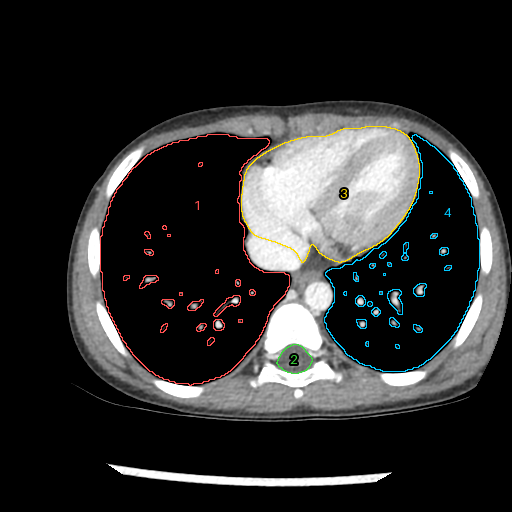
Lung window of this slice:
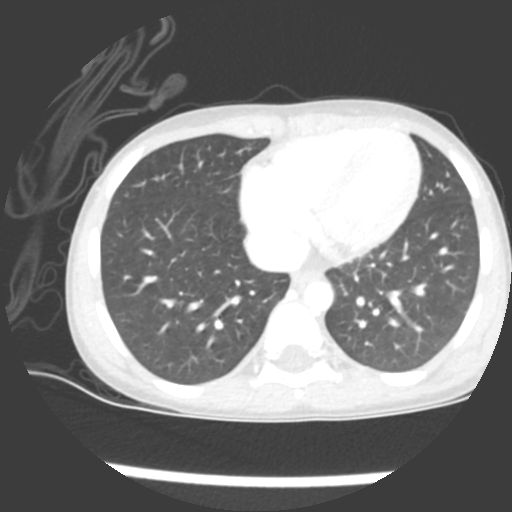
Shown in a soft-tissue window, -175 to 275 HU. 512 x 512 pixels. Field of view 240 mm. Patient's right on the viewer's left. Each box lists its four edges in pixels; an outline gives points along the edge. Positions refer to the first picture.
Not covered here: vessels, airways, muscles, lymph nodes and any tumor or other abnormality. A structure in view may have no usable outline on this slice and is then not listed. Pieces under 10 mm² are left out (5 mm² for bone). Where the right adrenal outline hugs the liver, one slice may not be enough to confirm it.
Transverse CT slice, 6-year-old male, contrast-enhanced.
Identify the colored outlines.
1: right lung
2: spinal canal
3: heart
4: left lung
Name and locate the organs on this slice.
Right lung: outline (207, 134) (269, 140) (268, 145) (249, 159) (239, 172) (239, 221) (244, 227) (243, 249) (249, 261) (264, 272) (288, 274) (289, 286) (269, 312) (255, 344) (230, 371) (189, 385) (163, 379) (149, 371) (122, 340) (108, 312) (102, 290) (100, 236) (110, 201) (133, 167) (147, 154) (167, 144) with a hole (146, 275) (155, 275) (158, 279) (140, 288) with a hole (234, 295) (240, 297) (239, 303) (226, 306) (215, 316) (215, 311)
Heart: outline (365, 126) (386, 126) (406, 134) (419, 163) (413, 201) (387, 237) (341, 262) (325, 257) (312, 244) (301, 262) (289, 247) (258, 237) (250, 231) (242, 216) (241, 194) (246, 169) (257, 157) (290, 140)
Spinal canal: left=276, top=344, right=312, bottom=373
Esophagus: left=293, top=269, right=321, bottom=289
Left lung: outline (414, 134) (434, 146) (453, 165) (471, 197) (479, 239) (479, 268) (473, 296) (451, 338) (418, 367) (405, 371) (382, 371) (347, 355) (326, 328) (324, 317) (334, 301) (334, 288) (325, 272) (361, 259) (384, 243) (406, 219) (418, 197) (422, 176) (420, 154) (411, 137) with a hole (420, 283) (426, 286) (424, 294) (417, 296) (413, 289) with a hole (393, 289) (401, 292) (398, 297) (402, 304) (401, 314) (387, 297)
Skeleton: left=88, top=230, right=99, bottom=273; outline (99, 304) (104, 308) (107, 313) (119, 337) (124, 350) (123, 352) (119, 351) (114, 346) (104, 331) (96, 310) (96, 307); outline (135, 151) (140, 152) (137, 160) (113, 191) (111, 193) (108, 193) (107, 187) (112, 174) (122, 161); left=156, top=381, right=201, bottom=397; outline (318, 362) (325, 363) (334, 373) (339, 376) (339, 379) (319, 379) (312, 381) (301, 388) (301, 394) (299, 396) (295, 394) (295, 391) (292, 387) (276, 381) (267, 381) (257, 385) (253, 384) (253, 382) (258, 378) (262, 369) (267, 364) (271, 364) (282, 371) (295, 374) (308, 370); left=265, top=304, right=321, bottom=355; left=383, top=372, right=423, bottom=385; outline (452, 154) (456, 154) (460, 157) (471, 170) (477, 183) (478, 192) (476, 195) (474, 195) (470, 191) (456, 168) (451, 158); outline (477, 298) (481, 299) (481, 308) (478, 317) (466, 338) (461, 343) (457, 344) (456, 337) (468, 311); left=480, top=230, right=491, bottom=271
Outer skin contour: outline (332, 100) (385, 102) (413, 110) (454, 137) (485, 176) (510, 233) (510, 302) (493, 349) (475, 383) (447, 403) (401, 413) (350, 419) (242, 421) (179, 413) (132, 398) (101, 379) (87, 364) (74, 340) (66, 285) (70, 248) (80, 214) (111, 162) (147, 131) (190, 112) (226, 106) (288, 105)